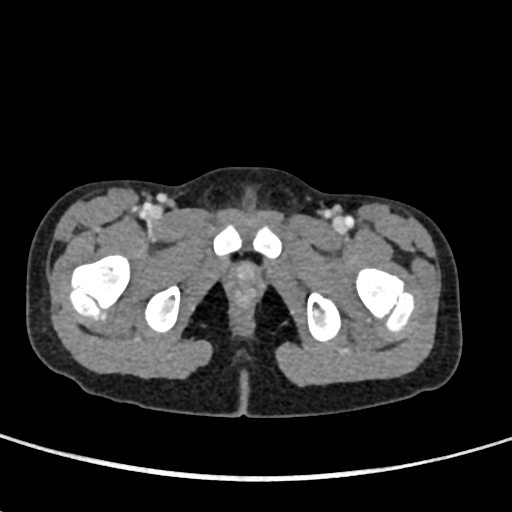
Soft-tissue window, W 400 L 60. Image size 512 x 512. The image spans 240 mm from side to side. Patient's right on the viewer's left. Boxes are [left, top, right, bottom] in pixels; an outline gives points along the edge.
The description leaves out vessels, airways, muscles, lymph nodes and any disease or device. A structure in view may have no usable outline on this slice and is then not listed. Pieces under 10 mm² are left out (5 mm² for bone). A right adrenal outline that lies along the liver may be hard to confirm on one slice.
Pediatric CT, axial slice, female, 4 years old, with contrast.
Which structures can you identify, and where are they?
| Label | Position |
|---|---|
| Right proximal femur | outline 114,255 122,256 128,262 129,278 127,284 100,318 89,319 78,311 72,300 72,276 80,266 93,264 |
| Rectum | [234, 288, 256, 307] |
| Left proximal femur | [356, 269, 413, 331] |
| Other bones | [145, 286, 179, 332]; [214, 225, 241, 255]; [253, 227, 281, 258]; [307, 293, 340, 341] |
| Skin surface | outline 234,166 274,168 321,190 396,200 416,208 434,222 455,261 461,313 459,361 443,384 398,405 339,417 296,421 208,420 151,413 93,395 41,361 31,345 26,326 26,270 34,234 54,203 69,191 93,182 140,180 173,184 |